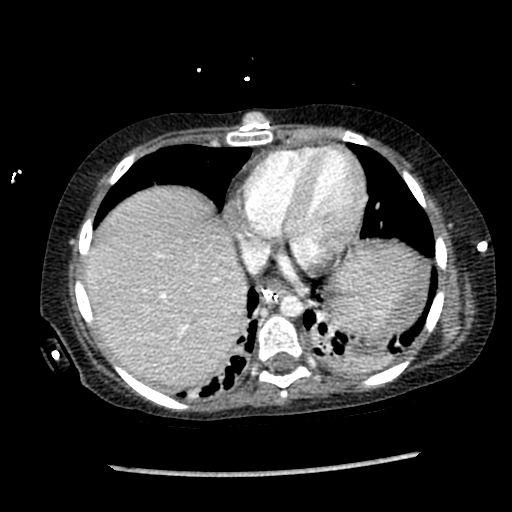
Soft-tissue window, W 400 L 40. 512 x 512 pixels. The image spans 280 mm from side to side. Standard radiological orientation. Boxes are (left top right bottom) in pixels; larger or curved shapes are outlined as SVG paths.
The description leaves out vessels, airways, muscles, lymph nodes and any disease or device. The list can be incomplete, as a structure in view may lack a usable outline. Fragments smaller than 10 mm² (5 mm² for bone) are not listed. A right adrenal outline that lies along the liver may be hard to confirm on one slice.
Pediatric CT, axial slice, 8-year-old girl, with intravenous and oral contrast.
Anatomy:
Spinal canal at (268 352 294 371). The right lung is at outline M186 145L249 149V156L229 179L222 205H217L203 191L186 183H158L152 180L150 185L126 195L97 219L98 210L110 189L140 159L163 148Z. The left lung is at outline M352 144L365 146L379 154L404 182L425 213L431 227V256L396 236L361 235L370 196L366 172L358 156L350 148Z; (400 319 423 345). Heart: outline M286 143L344 144L357 158L366 180V205L355 236L326 273L316 279L310 278L287 259L271 262L252 278L225 216L228 189L244 164L257 153Z. Esophagus: (261 285 282 307). Liver: outline M163 186L188 190L209 202L225 228L245 288L244 316L235 339L213 371L202 382L190 387L160 385L123 365L100 333L87 288L88 255L101 224L128 198Z; outline M377 244H394L404 248L411 255L414 267L409 282L390 316L380 327L371 328L368 325L371 316L368 296L362 292H339L335 286V277L347 255Z. Spleen: (328 295 368 332). The skeleton is at outline M78 283L81 284L88 297L91 310V318L89 321H87L81 314L78 307L75 293V287Z; (78 220 92 253); (110 156 132 183); outline M118 368L122 369L144 385L182 404L184 407L171 408L147 398L128 384L118 372Z; (227 131 272 145); (259 316 301 360); outline M300 367H304L309 372V374L295 379L285 387H280L271 382L262 381L259 377L260 374L263 372H267L274 376H284L291 374Z; (343 131 366 144); outline M402 363H406L405 367L394 378L383 383L374 385H369L366 383L371 377L376 374Z; (403 173 425 205); outline M440 293L443 295L441 311L434 326L431 329H429L427 326V317L434 299Z; (436 238 446 267). The outer skin contour is at outline M310 104L357 106L403 122L435 148L462 182L487 225L495 258V315L489 336L478 356L460 373L403 395L359 407L301 415L189 421L124 409L97 396L53 356L50 331L40 307L42 267L51 223L62 194L79 165L113 133L153 116Z.